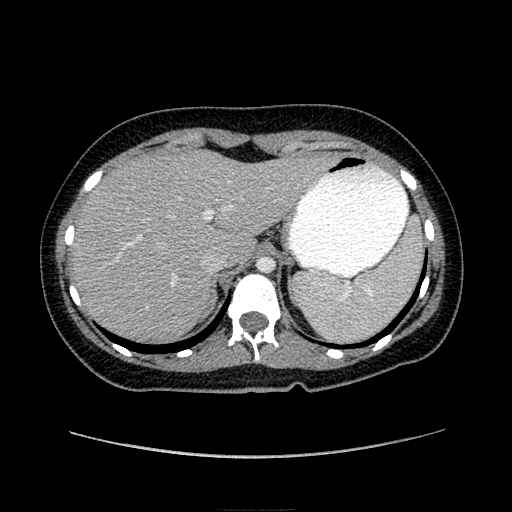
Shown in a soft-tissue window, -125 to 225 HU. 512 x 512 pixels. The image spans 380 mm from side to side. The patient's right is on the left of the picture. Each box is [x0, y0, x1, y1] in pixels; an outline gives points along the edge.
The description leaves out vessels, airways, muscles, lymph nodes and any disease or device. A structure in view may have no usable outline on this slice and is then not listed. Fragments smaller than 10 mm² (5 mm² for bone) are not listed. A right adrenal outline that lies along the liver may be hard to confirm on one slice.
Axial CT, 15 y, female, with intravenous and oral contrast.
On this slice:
| Label | Position |
|---|---|
| Spinal canal | [239, 312, 268, 331] |
| Right lung | outline 218,317 218,323 209,334 193,345 186,347 184,349 180,349 178,351 167,351 165,353 144,353 141,351 129,349 119,343 116,343 110,337 113,335 118,338 134,342 136,344 149,346 174,344 177,342 181,342 183,340 187,340 197,335 207,328 |
| Left lung | [383, 323, 394, 333] |
| Liver | outline 167,149 207,150 243,164 309,154 336,154 338,157 280,219 259,234 246,262 230,266 215,276 199,317 190,330 169,339 149,340 118,331 88,308 74,277 73,252 80,216 98,184 121,164 |
| Spleen | outline 413,214 419,217 421,225 422,253 417,280 403,305 381,329 364,339 338,343 320,335 294,299 290,288 293,277 302,271 312,271 327,274 341,282 350,282 367,274 394,250 |
| Stomach | outline 345,156 370,160 398,179 407,194 408,214 400,234 383,257 365,271 344,278 321,269 301,267 284,241 300,198 |
| Bones | [64, 226, 74, 244]; [70, 286, 79, 304]; outline 100,171 101,175 98,182 91,189 86,190 84,187 86,181 93,174; [113, 344, 130, 356]; [178, 350, 191, 357]; outline 249,275 264,277 271,283 279,308 279,316 273,325 273,335 277,345 263,339 258,341 256,343 259,355 258,359 255,358 252,343 242,333 238,340 235,340 231,345 229,344 233,332 232,318 228,313 229,307 233,301 237,285 with a hole 251,310 265,314 269,320 269,325 253,339 242,330 238,321 244,312; [327, 349, 342, 358]; [373, 335, 390, 350]; [401, 171, 416, 189]; [420, 278, 428, 296]; [425, 220, 434, 239] |
| Skin surface | outline 278,104 333,104 367,112 399,131 427,161 453,208 463,256 461,296 447,335 432,353 418,361 321,391 298,387 262,393 133,391 103,380 87,368 61,338 48,312 42,289 42,229 50,206 69,172 104,133 142,114 190,106 |